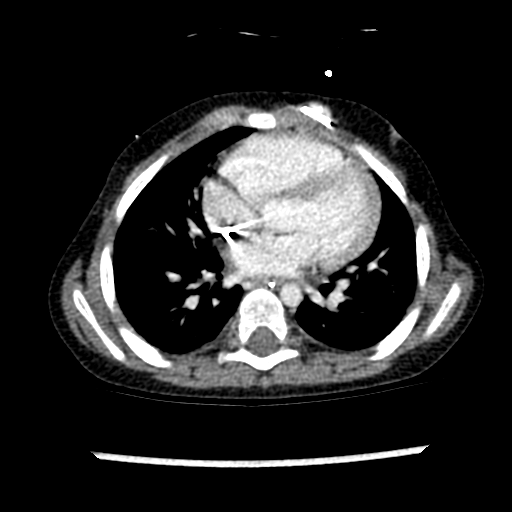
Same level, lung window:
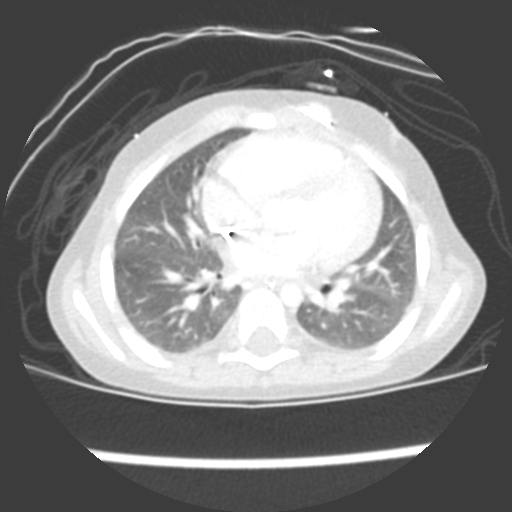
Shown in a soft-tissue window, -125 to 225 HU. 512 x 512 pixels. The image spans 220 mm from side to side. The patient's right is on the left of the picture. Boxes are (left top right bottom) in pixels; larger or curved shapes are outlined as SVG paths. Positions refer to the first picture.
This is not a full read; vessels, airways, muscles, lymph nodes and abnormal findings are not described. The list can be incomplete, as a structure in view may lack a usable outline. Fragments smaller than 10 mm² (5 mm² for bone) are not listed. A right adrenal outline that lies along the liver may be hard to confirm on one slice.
Transverse CT slice, boy aged 2, with intravenous contrast.
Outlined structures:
The right lung is at outline M235 127L245 128L248 132L215 155L193 189L194 213L201 225L189 215L184 218L192 244L194 246L197 240L206 244L217 254L221 265L217 269L204 267L191 278L170 270H165L164 275L170 283L181 284L188 293L181 304L187 311H194L202 298L213 290L228 291L238 286L241 292L234 310L214 337L185 351H168L141 334L122 309L114 277L116 237L134 201L166 166L208 138Z; 27.9 cm². Heart: outline M280 130L310 134L338 146L365 168L377 187L380 214L373 237L345 265L322 275L288 279L269 273H248L223 256L207 222L204 190L218 160L250 136Z; 38.4 cm². Spinal canal: (250 329 276 353). Esophagus: (264 277 281 291). The left lung is at outline M384 187L403 207L413 233V289L399 318L385 334L367 345L350 347L339 340L332 341L308 331L298 320V309L303 304H312L320 312L338 315L344 311L343 304L356 298L350 289L363 287V280L376 272L384 277L393 296L398 293V284L391 280L390 271L380 263L392 245L382 247L371 258L364 257L376 241L382 223Z; 13.1 cm². Bones: outline M76 290L79 291L83 296L100 329L123 354V357L121 359L114 356L92 324L76 306L74 301V292Z; (100 247 114 307); outline M164 156L166 157L162 164L139 191L121 217L119 218L117 215V208L127 189L141 173Z; outline M122 328L128 330L151 346L156 350L164 361L169 363V365L157 366L143 360L133 351L123 338L120 332Z; outline M241 349L261 358L278 352L280 350H294L297 352V354L293 357H289L279 361L267 369H258L241 360H236L229 365L227 362H223L220 364L217 362V358L220 352H237Z; (239 288 286 342); (249 113 275 128); outline M356 147H361L367 151L394 175L403 188V197L405 201H403L381 176L369 165Z; outline M416 309L418 312L415 321L409 333L403 341L386 356L379 359H372L371 358L378 352L377 348L380 343L412 311Z; (416 226 429 285); outline M454 284H456L459 289L457 297L436 328L430 333H428L427 332L429 326L440 310L444 300Z. Skin surface at outline M246 90L320 93L360 103L384 117L424 161L453 224L479 265L483 280L479 305L468 326L452 347L424 372L388 385L312 397L265 400L174 397L102 381L80 364L61 339L49 309L52 276L117 157L139 134L172 112L209 96Z.